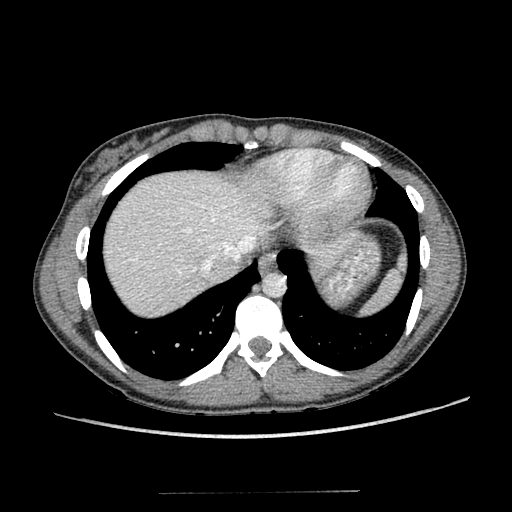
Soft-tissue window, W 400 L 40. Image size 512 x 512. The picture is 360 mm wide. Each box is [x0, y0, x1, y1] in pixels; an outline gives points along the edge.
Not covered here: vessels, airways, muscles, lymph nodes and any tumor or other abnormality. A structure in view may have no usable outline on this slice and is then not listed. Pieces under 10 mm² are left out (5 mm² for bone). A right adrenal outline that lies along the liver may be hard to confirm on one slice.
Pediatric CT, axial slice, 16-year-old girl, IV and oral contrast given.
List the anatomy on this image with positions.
| Label | Position |
|---|---|
| Right breast | outline 199,115 225,115 228,118 202,121 147,147 74,199 68,202 65,200 76,169 86,156 100,144 140,126; 17.1 cm² |
| Right lung | outline 208,142 237,146 239,150 231,159 214,168 167,169 137,179 115,202 101,232 99,253 106,282 122,308 143,321 166,318 246,270 257,275 236,303 231,330 220,349 188,373 172,378 160,377 126,361 104,332 89,280 90,237 111,194 136,169 176,146; 58.8 cm² |
| Liver | outline 178,171 210,172 242,183 262,211 268,231 251,259 236,274 161,316 149,317 132,310 116,291 104,261 104,237 113,211 137,183 150,176; outline 353,228 356,228 360,231 361,235 359,239 344,250 330,263 316,280 312,279 309,261 301,252 301,250 315,246 329,238; 92.9 cm² |
| Heart | outline 297,147 321,148 359,158 366,164 372,186 368,205 355,223 308,245 295,242 278,228 245,181 248,167 257,159; 44.9 cm² |
| Spinal canal | outline 260,336 266,339 270,343 270,346 265,352 258,354 252,351 248,345 253,338 |
| Esophagus | outline 265,254 273,254 276,258 276,266 274,270 268,273 262,273 259,270 258,266 259,259; 1.5 cm² |
| Left lung | outline 291,258 301,261 321,302 344,318 371,318 387,309 406,288 409,291 409,308 392,346 377,359 352,369 332,367 307,355 294,341 284,320 283,303 288,290 288,276 281,266; outline 380,171 403,190 415,212 418,241 417,249 413,256 410,253 406,237 400,226 392,219 371,211 371,207 377,198 377,174; 43.5 cm² |
| Left breast | outline 315,122 338,124 374,136 401,151 415,166 415,168 414,169 410,167 405,167 389,161 362,145 338,133 317,125; 6.2 cm² |
| Stomach | outline 364,235 372,237 377,243 380,255 378,269 362,290 348,303 341,307 332,307 322,298 318,290 318,282 361,241; 12.6 cm² |
| Spleen | outline 402,252 405,253 405,271 397,292 379,310 368,315 361,315 360,311 363,306 377,291 387,274 397,266; 5.1 cm² |
| Bones | outline 85,227 89,229 87,251 85,256 83,258 80,258 76,254 75,244 78,234; outline 81,277 86,280 89,287 90,303 87,308 84,308 81,304 77,292 77,282; outline 97,331 104,336 114,350 120,363 125,370 124,371 115,365 99,346 95,337 95,333; outline 143,155 147,156 145,160 131,171 111,191 105,194 102,192 108,180 119,169 137,157; outline 257,295 267,298 277,306 281,318 279,332 287,332 304,355 333,370 337,375 319,372 302,365 281,342 279,344 281,355 276,357 265,375 261,376 245,360 245,357 238,353 240,349 238,344 227,354 217,373 188,385 182,384 208,365 224,348 234,332 240,333 236,327 236,311 244,300 with a hole 258,335 268,339 272,345 266,354 270,359 256,363 250,359 253,352 248,347 248,342; [245, 142, 257, 148]; outline 342,142 350,143 365,150 378,160 380,164 374,166 358,156 346,151 341,146; outline 407,186 412,187 421,196 424,205 421,211 418,211 412,204 406,191; outline 418,290 421,290 422,294 418,315 413,327 407,333 406,331 408,316 412,307 412,302; outline 423,236 426,238 430,249 430,258 428,264 425,267 421,264 420,261 420,240 |
| Skin surface | outline 201,114 230,114 246,118 287,116 348,126 391,144 430,179 459,228 465,250 465,282 457,305 439,334 400,377 368,395 332,407 289,413 188,415 155,409 129,399 85,368 52,334 34,300 34,270 40,250 81,163 97,147 119,134 156,122 |